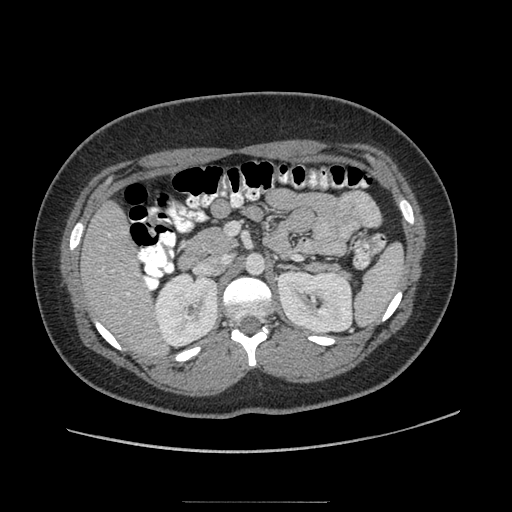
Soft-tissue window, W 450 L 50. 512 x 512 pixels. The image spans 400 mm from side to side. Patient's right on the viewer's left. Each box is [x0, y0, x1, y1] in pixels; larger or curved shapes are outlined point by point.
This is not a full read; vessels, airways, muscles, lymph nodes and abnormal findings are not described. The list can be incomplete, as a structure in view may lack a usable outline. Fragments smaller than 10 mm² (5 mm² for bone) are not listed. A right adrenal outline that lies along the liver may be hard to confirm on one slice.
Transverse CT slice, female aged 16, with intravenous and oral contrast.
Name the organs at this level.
Liver, large intestine, right kidney, small intestine, duodenum, pancreas, spinal canal, left adrenal gland, left kidney and spleen.
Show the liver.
Outline 108,200 116,203 126,218 141,277 151,299 156,327 169,347 166,355 145,355 126,346 99,318 86,297 80,265 82,245 90,220.
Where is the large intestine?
Outline 134,181 143,182 152,194 166,192 172,198 165,212 177,236 173,258 175,269 162,277 153,290 146,280 130,232 128,213 122,196 125,186; outline 251,159 310,166 321,163 349,164 371,174 375,183 369,189 342,187 324,192 278,185 258,199 244,201 237,207 231,207 227,197 217,197 208,207 198,210 189,209 183,196 171,186 172,175 185,168 204,164 232,166; [349, 228, 387, 268].
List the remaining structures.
Right kidney: outline 183,273 189,274 194,280 209,278 215,282 217,317 212,328 205,335 184,345 174,346 167,343 162,336 156,318 155,303 164,285 173,277
Small intestine: outline 172,201 179,202 191,211 203,211 209,218 206,221 195,223 187,233 181,233 176,229 168,212 168,209; [210, 199, 230, 219]; [241, 205, 263, 222]; outline 275,188 286,188 300,194 325,193 336,196 348,191 365,192 378,207 381,223 375,228 357,227 349,235 347,249 342,256 300,252 283,259 262,242 266,231 273,229 292,211 276,209 266,202 266,194
Duodenum: [177, 250, 200, 270]
Pancreas: [186, 227, 237, 254]; outline 316,262 337,264 346,270 349,273 350,277 349,279 347,279 341,274 334,271 309,271 304,268 306,264
Spinal canal: [239, 317, 261, 333]
Left adrenal gland: [277, 264, 299, 269]
Left kidney: outline 287,272 303,272 313,276 332,273 342,277 349,285 351,293 350,326 340,331 317,331 289,320 278,290 278,277
Spleen: outline 397,241 401,244 403,252 403,268 398,284 379,315 370,323 359,327 354,311 354,299 363,285 363,275 378,261 387,246
Bones: [70, 223, 83, 248]; outline 97,323 101,324 115,338 119,344 120,349 113,346 103,337 96,327; outline 197,346 199,347 199,350 195,355 183,361 178,361 176,359 176,356 178,354; [223, 278, 270, 304]; outline 264,327 267,330 266,338 256,346 255,365 249,365 248,355 246,351 239,342 231,338 232,332 236,329 245,336 250,338 258,332 262,331 262,328; [308, 335, 334, 345]; outline 398,292 401,294 401,299 397,307 387,318 383,320 383,315 390,302; [400, 200, 413, 222]
Skin surface: outline 237,92 306,92 333,96 364,106 401,130 429,161 451,205 457,238 457,265 449,301 427,344 400,374 382,387 343,403 285,415 246,413 225,419 197,419 120,401 76,375 59,355 46,331 32,271 32,244 40,206 67,158 107,123 163,102